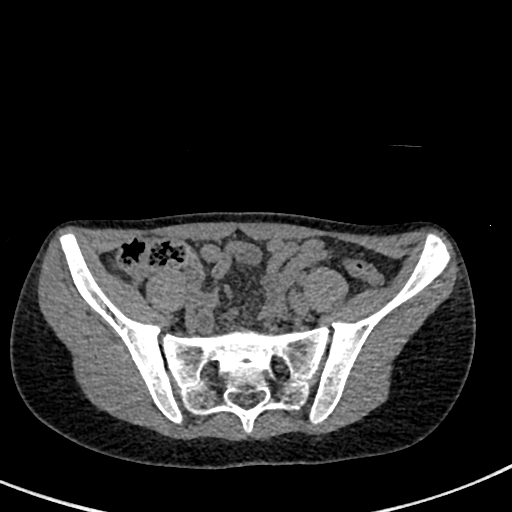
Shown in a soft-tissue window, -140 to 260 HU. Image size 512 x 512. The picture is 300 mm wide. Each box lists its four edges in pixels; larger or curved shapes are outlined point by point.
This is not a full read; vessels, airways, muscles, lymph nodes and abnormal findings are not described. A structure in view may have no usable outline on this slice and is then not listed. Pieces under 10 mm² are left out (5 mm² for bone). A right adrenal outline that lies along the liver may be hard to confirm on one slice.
Pediatric CT, axial slice, girl aged 14.
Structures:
| Structure | Location |
|---|---|
| Small intestine | outline (230, 239) (249, 241) (258, 245) (262, 251) (262, 259) (255, 267) (244, 267) (236, 259) (232, 261) (229, 269) (218, 283) (218, 302) (214, 310) (213, 332) (211, 334) (201, 334) (196, 328) (196, 315) (202, 297) (213, 279) (210, 271) (214, 264) (204, 260) (199, 250) (206, 243) (214, 244) (221, 248); outline (272, 239) (297, 243) (310, 239) (322, 239) (325, 248) (328, 251) (334, 251) (332, 255) (317, 265) (307, 267) (297, 275) (286, 297) (289, 317) (281, 322) (258, 318) (266, 297) (266, 291) (260, 281) (266, 272) (271, 255) (266, 249) (265, 243) |
| Large intestine | outline (146, 236) (170, 237) (186, 242) (197, 253) (201, 261) (201, 267) (199, 269) (161, 267) (149, 275) (140, 285) (133, 284) (123, 274) (110, 267) (109, 257) (125, 240); outline (345, 258) (357, 258) (373, 264) (383, 274) (384, 282) (381, 285) (372, 286) (362, 279) (358, 279) (351, 276) (346, 271) (342, 263) (342, 260) |
| Bones | outline (66, 234) (74, 236) (89, 272) (111, 303) (127, 318) (159, 328) (157, 345) (171, 394) (181, 415) (179, 422) (171, 420) (161, 411) (121, 336) (78, 291) (60, 241); outline (322, 327) (328, 330) (327, 339) (317, 367) (307, 379) (305, 401) (299, 406) (263, 409) (254, 418) (250, 431) (232, 411) (203, 414) (189, 409) (164, 351) (167, 334) (177, 338) (210, 338) (237, 332) (280, 336) with a hole (275, 352) (290, 368) (291, 375) (283, 382) (269, 370) (269, 359) with a hole (210, 359) (220, 362) (222, 381) (219, 386) (199, 380) (201, 366) with a hole (253, 387) (263, 389) (266, 397) (249, 410) (227, 399) (229, 391); outline (430, 234) (439, 238) (445, 246) (449, 256) (445, 266) (428, 284) (391, 309) (374, 325) (350, 368) (338, 401) (326, 417) (315, 423) (310, 414) (332, 346) (335, 331) (332, 323) (358, 322) (378, 312) (390, 302) (413, 273) |
| Skin surface | outline (199, 212) (281, 212) (353, 224) (424, 221) (444, 229) (457, 245) (469, 277) (475, 311) (475, 342) (463, 388) (441, 423) (418, 442) (382, 455) (310, 465) (248, 465) (225, 469) (133, 463) (83, 447) (44, 424) (26, 405) (14, 382) (10, 334) (24, 280) (47, 236) (59, 225) (73, 220) (139, 220) |